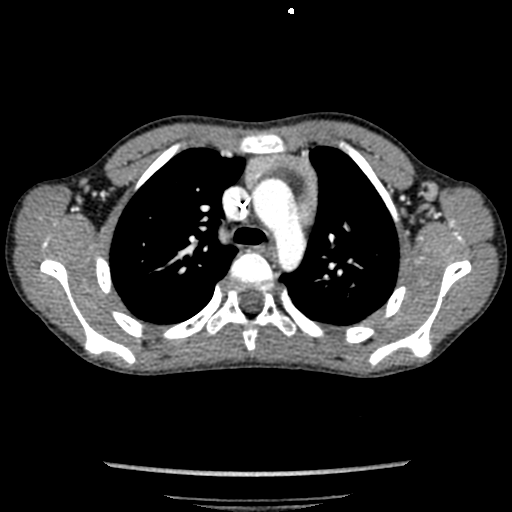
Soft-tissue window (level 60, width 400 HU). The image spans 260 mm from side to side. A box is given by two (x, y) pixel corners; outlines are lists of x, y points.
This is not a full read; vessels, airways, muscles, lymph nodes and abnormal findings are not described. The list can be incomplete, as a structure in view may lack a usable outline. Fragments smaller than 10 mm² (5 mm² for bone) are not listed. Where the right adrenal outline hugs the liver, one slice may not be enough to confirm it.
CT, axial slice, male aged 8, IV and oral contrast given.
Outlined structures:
- Right lung: outline (193, 148) (212, 150) (222, 158) (243, 162) (239, 176) (221, 192) (222, 214) (215, 230) (217, 242) (224, 247) (232, 246) (236, 251) (223, 276) (214, 283) (209, 300) (198, 311) (180, 321) (149, 321) (132, 311) (114, 284) (110, 265) (114, 234) (120, 217) (136, 193) (174, 157) with a hole (201, 203) (209, 203) (212, 207) (207, 214) (210, 218) (205, 232) (196, 227) (202, 215) (198, 209) with a hole (191, 233) (200, 239) (200, 244) (194, 256) (184, 259) (188, 267) (184, 274) (178, 276) (175, 273) (180, 262) (160, 272) (147, 273) (186, 245)
- Vertebral canal: (239, 290)-(262, 313)
- Thymus: outline (276, 155) (288, 155) (301, 158) (312, 166) (315, 172) (317, 187) (317, 198) (313, 211) (310, 210) (308, 193) (302, 179) (297, 174) (287, 169) (274, 169) (268, 171) (259, 177) (250, 187) (248, 186) (245, 175) (247, 163) (257, 157)
- Esophagus: (265, 247)-(274, 259)
- Left lung: outline (322, 146) (342, 152) (369, 181) (391, 219) (397, 240) (397, 270) (391, 292) (379, 306) (349, 323) (309, 317) (295, 305) (288, 286) (281, 279) (284, 274) (290, 274) (301, 266) (316, 224) (320, 179) (310, 153) with a hole (345, 219) (352, 228) (350, 232) (341, 228) with a hole (329, 231) (336, 235) (338, 244) (330, 251) (326, 239) with a hole (323, 253) (337, 261) (345, 271) (327, 288) (321, 282) (312, 282) (321, 276) (327, 264) (326, 260) (318, 258) with a hole (350, 256) (364, 269) (358, 270) (345, 264) (345, 260)
- Bone: outline (47, 259) (57, 261) (64, 267) (71, 297) (87, 324) (94, 331) (106, 339) (127, 348) (134, 357) (134, 361) (132, 363) (126, 361) (122, 356) (114, 351) (112, 352) (109, 350) (104, 350) (96, 354) (92, 353) (86, 348) (87, 338) (85, 330) (74, 312) (63, 286) (55, 277) (40, 270) (42, 262); (96, 259)-(110, 292); outline (114, 312) (125, 314) (134, 319) (140, 325) (139, 337) (136, 337) (128, 333) (116, 321) (113, 315); outline (175, 145) (177, 145) (177, 149) (175, 152) (140, 185) (136, 186) (142, 174) (153, 162) (166, 150); outline (216, 286) (219, 288) (221, 297) (215, 311) (217, 312) (223, 307) (228, 299) (228, 293) (233, 291) (236, 294) (237, 306) (243, 314) (244, 321) (229, 321) (221, 329) (214, 333) (210, 333) (208, 331) (206, 322) (198, 331) (184, 338) (169, 338) (165, 334) (169, 329) (190, 319) (210, 302) (214, 295); (232, 253)-(272, 282); (241, 135)-(283, 153); (243, 329)-(256, 349); outline (267, 294) (269, 294) (272, 297) (273, 303) (279, 312) (283, 316) (288, 318) (295, 325) (295, 330) (292, 334) (287, 335) (277, 326) (270, 323) (266, 322) (264, 324) (261, 324) (257, 322) (257, 318) (264, 308) (265, 297); outline (284, 291) (291, 304) (302, 315) (319, 328) (321, 331) (319, 335) (312, 336) (306, 333) (296, 323) (284, 306) (282, 300) (282, 293); outline (342, 143) (356, 151) (368, 163) (379, 182) (389, 195) (397, 213) (397, 216) (395, 218) (368, 176) (348, 152) (340, 145); (347, 326)-(372, 343); outline (464, 260) (469, 262) (471, 268) (466, 274) (457, 279) (442, 296) (439, 309) (429, 329) (428, 343) (431, 347) (429, 352) (423, 357) (420, 357) (415, 354) (410, 346) (401, 346) (392, 350) (376, 363) (372, 364) (369, 361) (370, 356) (378, 348) (410, 336) (423, 325) (436, 305) (445, 269) (452, 263); (386, 287)-(405, 316)
- Body surface (skin): outline (310, 112) (350, 114) (379, 126) (432, 168) (475, 186) (489, 199) (499, 216) (510, 249) (509, 263) (501, 284) (479, 318) (429, 363) (375, 378) (268, 368) (167, 375) (124, 374) (98, 367) (70, 350) (16, 292) (4, 263) (3, 242) (16, 203) (34, 185) (85, 168) (131, 131) (161, 118) (203, 115) (267, 120)